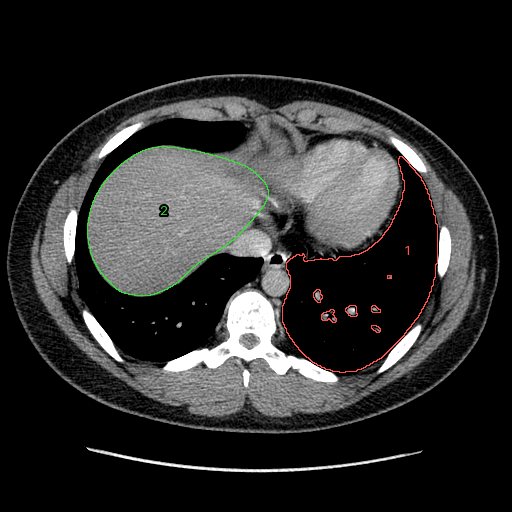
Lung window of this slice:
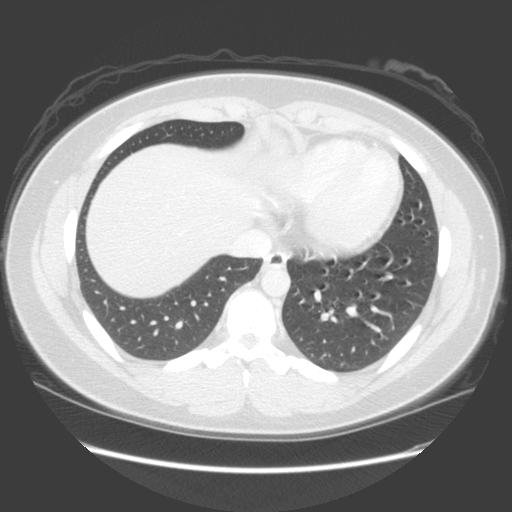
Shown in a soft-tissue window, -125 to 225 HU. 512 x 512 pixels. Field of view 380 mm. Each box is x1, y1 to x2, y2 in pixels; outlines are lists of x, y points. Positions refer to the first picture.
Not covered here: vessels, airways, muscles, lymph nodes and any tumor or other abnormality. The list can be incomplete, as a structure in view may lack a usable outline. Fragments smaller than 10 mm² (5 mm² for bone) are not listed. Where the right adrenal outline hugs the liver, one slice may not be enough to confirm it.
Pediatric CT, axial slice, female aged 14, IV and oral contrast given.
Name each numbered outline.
1: left lung
2: liver
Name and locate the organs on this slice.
Right lung: outline [177, 118, 197, 122, 238, 122, 245, 131, 234, 145, 224, 149, 158, 143, 120, 161, 97, 186, 87, 210, 85, 244, 89, 259, 108, 286, 132, 298, 159, 296, 180, 285, 220, 254, 253, 258, 255, 276, 228, 297, 212, 331, 196, 347, 172, 359, 142, 359, 126, 352, 114, 341, 82, 295, 76, 266, 76, 230, 92, 181, 108, 156, 137, 132]
Liver: outline [158, 146, 200, 151, 245, 165, 265, 182, 268, 196, 259, 212, 233, 240, 199, 262, 178, 282, 150, 295, 128, 294, 116, 289, 92, 258, 87, 237, 89, 212, 99, 188, 121, 163, 142, 150]
Spinal canal: x1=241 y1=334 x2=257 y2=348
Esophagus: x1=266 y1=248 x2=287 y2=266
Heart: outline [332, 134, 356, 135, 382, 145, 399, 168, 398, 194, 387, 220, 369, 239, 352, 249, 331, 247, 308, 235, 304, 230, 300, 203, 269, 179, 272, 168, 279, 161, 313, 140]
Left lung: outline [399, 156, 421, 177, 435, 215, 437, 263, 431, 291, 418, 317, 381, 358, 356, 371, 325, 369, 298, 349, 282, 322, 282, 305, 290, 287, 286, 262, 302, 253, 305, 261, 335, 260, 339, 256, 358, 254, 376, 242, 390, 225, 402, 198, 404, 181, 398, 164] with a hole [317, 289, 322, 296, 319, 302, 313, 296] with a hole [350, 305, 356, 307, 355, 316, 345, 310] with a hole [331, 309, 336, 320, 323, 320, 321, 315]
Skeleton: x1=63 y1=211 x2=76 y2=260; outline [84, 312, 88, 313, 93, 317, 109, 337, 115, 351, 120, 358, 119, 360, 107, 352, 94, 337, 84, 319]; outline [135, 124, 139, 125, 128, 137, 113, 149, 104, 155, 100, 156, 99, 154, 102, 148, 110, 139, 123, 129]; outline [250, 291, 258, 293, 268, 301, 273, 311, 275, 329, 270, 336, 270, 343, 286, 358, 292, 356, 298, 360, 306, 360, 330, 372, 335, 377, 334, 381, 312, 379, 302, 374, 298, 367, 292, 366, 279, 374, 262, 357, 248, 360, 236, 355, 228, 357, 214, 368, 202, 360, 186, 370, 165, 369, 172, 360, 193, 351, 210, 351, 225, 342, 230, 336, 227, 326, 229, 306, 236, 297] with a hole [246, 332, 252, 332, 260, 339, 260, 342, 250, 350, 238, 342, 240, 335]; x1=243 y1=370 x2=249 y2=386; outline [417, 326, 419, 326, 420, 329, 419, 333, 405, 353, 389, 367, 380, 371, 380, 368, 391, 351, 405, 336]; outline [393, 138, 399, 140, 414, 151, 424, 165, 424, 171, 417, 169, 410, 163, 393, 143]; x1=438 y1=228 x2=451 y2=274
Outer skin contour: outline [216, 74, 289, 76, 358, 90, 402, 110, 425, 125, 472, 172, 495, 220, 499, 277, 479, 339, 463, 362, 434, 388, 385, 413, 329, 429, 305, 433, 207, 431, 146, 419, 104, 405, 62, 379, 34, 348, 16, 313, 6, 270, 12, 219, 34, 171, 61, 138, 106, 106, 155, 86]